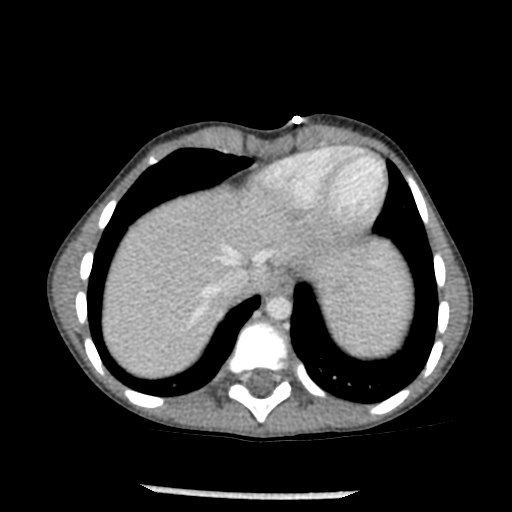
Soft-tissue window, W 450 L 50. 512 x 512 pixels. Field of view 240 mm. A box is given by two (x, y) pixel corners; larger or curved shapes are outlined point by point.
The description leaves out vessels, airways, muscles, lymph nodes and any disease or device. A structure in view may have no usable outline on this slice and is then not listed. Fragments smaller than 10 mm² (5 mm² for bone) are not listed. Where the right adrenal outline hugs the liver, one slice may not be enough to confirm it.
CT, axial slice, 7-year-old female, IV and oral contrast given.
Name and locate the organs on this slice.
The spinal canal is at (248, 367)-(274, 393). Right lung: outline (181, 148) (215, 150) (243, 156) (251, 162) (212, 186) (169, 199) (166, 209) (155, 205) (127, 227) (113, 252) (103, 283) (100, 330) (105, 348) (116, 364) (131, 376) (141, 380) (166, 379) (188, 370) (202, 357) (219, 324) (233, 308) (254, 296) (259, 298) (259, 304) (239, 329) (231, 351) (211, 379) (183, 393) (154, 395) (119, 380) (102, 360) (90, 330) (88, 284) (98, 244) (120, 200) (144, 171). Left lung: outline (388, 161) (395, 165) (407, 184) (425, 230) (437, 292) (437, 321) (431, 349) (418, 374) (385, 399) (363, 403) (339, 397) (311, 378) (292, 345) (291, 317) (295, 288) (305, 283) (313, 293) (329, 338) (347, 356) (360, 361) (385, 360) (404, 346) (416, 308) (414, 279) (400, 249) (389, 237) (375, 230) (388, 191); (388, 308)-(397, 317). Heart at outline (340, 144) (373, 150) (384, 159) (386, 168) (386, 189) (380, 207) (369, 228) (352, 241) (329, 246) (317, 244) (276, 199) (244, 184) (254, 171) (278, 159) (312, 148). The esophagus is at (270, 274)-(294, 294). Liver: outline (219, 188) (245, 190) (273, 202) (318, 248) (342, 248) (369, 241) (391, 246) (407, 272) (411, 288) (409, 314) (399, 337) (404, 302) (396, 282) (384, 268) (375, 264) (358, 267) (337, 289) (322, 293) (318, 282) (303, 268) (275, 263) (277, 249) (269, 246) (258, 249) (244, 264) (223, 275) (221, 288) (232, 299) (186, 366) (161, 376) (143, 376) (122, 366) (110, 350) (102, 324) (106, 284) (120, 245) (146, 214) (178, 198). The spleen is at outline (365, 268) (381, 270) (395, 286) (400, 301) (395, 336) (387, 346) (376, 351) (347, 345) (333, 327) (325, 303) (327, 298) (336, 295) (356, 273). Bones: (75, 292)-(86, 322); (80, 252)-(92, 279); (85, 339)-(103, 374); (98, 200)-(115, 228); (125, 390)-(162, 407); outline (286, 381) (290, 387) (289, 395) (276, 404) (268, 412) (263, 421) (259, 421) (249, 408) (229, 395) (231, 387) (237, 384) (243, 386) (252, 397) (264, 399) (269, 397) (280, 384); (230, 323)-(285, 372); (297, 365)-(323, 396); (371, 390)-(408, 414); (408, 178)-(428, 222); (424, 341)-(442, 375); (434, 255)-(445, 286); (438, 301)-(449, 332). Skin surface: outline (312, 114) (344, 116) (383, 133) (400, 150) (431, 201) (463, 260) (471, 285) (471, 321) (455, 360) (437, 385) (414, 406) (385, 423) (349, 433) (318, 433) (284, 440) (217, 435) (163, 425) (125, 408) (87, 375) (64, 342) (53, 319) (47, 296) (47, 279) (61, 244) (134, 156) (156, 137) (199, 122) (271, 128) (292, 119) (298, 124) (301, 116).